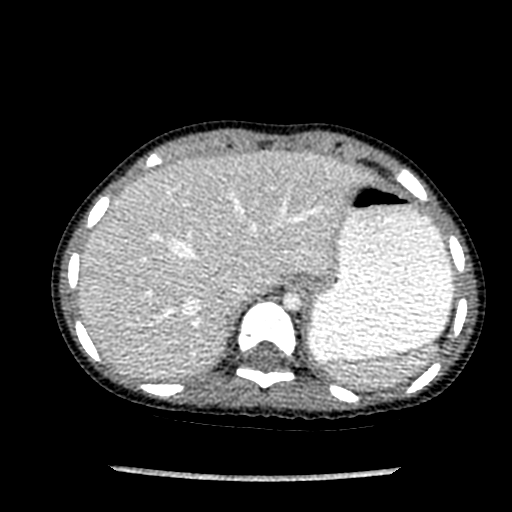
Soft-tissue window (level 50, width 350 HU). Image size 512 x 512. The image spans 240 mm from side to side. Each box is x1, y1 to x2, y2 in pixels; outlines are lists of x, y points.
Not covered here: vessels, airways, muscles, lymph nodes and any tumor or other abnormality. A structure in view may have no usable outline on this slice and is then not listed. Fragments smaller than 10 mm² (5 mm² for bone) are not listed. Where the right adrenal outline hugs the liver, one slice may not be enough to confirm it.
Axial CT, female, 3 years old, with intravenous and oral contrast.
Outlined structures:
[{"structure": "spinal canal", "location": ["outline [260, 341, 271, 342, 279, 349, 281, 353, 281, 360, 279, 363, 267, 372, 259, 370, 251, 362, 249, 358, 250, 350, 255, 344]"]},
{"structure": "esophagus", "location": ["outline [293, 274, 313, 275, 319, 278, 320, 284, 314, 291, 305, 296, 299, 291, 287, 286, 286, 279]"]},
{"structure": "liver", "location": ["outline [262, 150, 323, 154, 370, 168, 374, 174, 371, 180, 357, 185, 345, 196, 333, 239, 333, 273, 325, 277, 312, 272, 293, 271, 260, 292, 242, 307, 219, 357, 187, 379, 143, 382, 119, 373, 106, 361, 88, 334, 78, 304, 77, 281, 82, 251, 94, 226, 118, 192, 151, 168, 193, 156]"]},
{"structure": "spleen", "location": ["outline [432, 344, 437, 345, 437, 353, 427, 366, 399, 384, 377, 391, 357, 391, 340, 385, 332, 380, 322, 367, 339, 360, 381, 361, 395, 359]"]},
{"structure": "stomach", "location": ["outline [373, 182, 403, 190, 424, 206, 438, 223, 449, 249, 454, 273, 451, 313, 442, 332, 419, 347, 386, 357, 339, 357, 314, 364, 303, 346, 308, 301, 336, 274, 337, 238, 347, 199, 354, 191]"]},
{"structure": "skeleton", "location": ["x1=68 y1=254 x2=79 y2=287", "x1=76 y1=322 x2=98 y2=360", "x1=88 y1=197 x2=108 y2=226", "x1=142 y1=384 x2=181 y2=396", "x1=147 y1=154 x2=161 y2=165", "outline [240, 368, 260, 371, 264, 374, 270, 372, 290, 372, 293, 375, 293, 377, 290, 380, 274, 382, 266, 387, 263, 387, 253, 380, 238, 375, 237, 371]", "outline [264, 302, 271, 302, 280, 306, 289, 318, 295, 342, 289, 354, 267, 339, 263, 339, 247, 349, 243, 350, 240, 347, 239, 336, 244, 317, 251, 308]", "x1=331 y1=386 x2=357 y2=402", "x1=397 y1=170 x2=426 y2=199", "x1=408 y1=363 x2=439 y2=392", "x1=449 y1=236 x2=464 y2=270", "x1=454 y1=299 x2=466 y2=334"]},
{"structure": "outer skin contour", "location": ["outline [213, 120, 336, 124, 383, 141, 425, 172, 463, 222, 477, 252, 485, 284, 485, 312, 477, 343, 449, 386, 428, 401, 398, 411, 349, 419, 308, 421, 208, 416, 155, 409, 114, 395, 84, 371, 60, 332, 52, 303, 52, 266, 66, 226, 96, 185, 140, 146, 170, 130]"]}]